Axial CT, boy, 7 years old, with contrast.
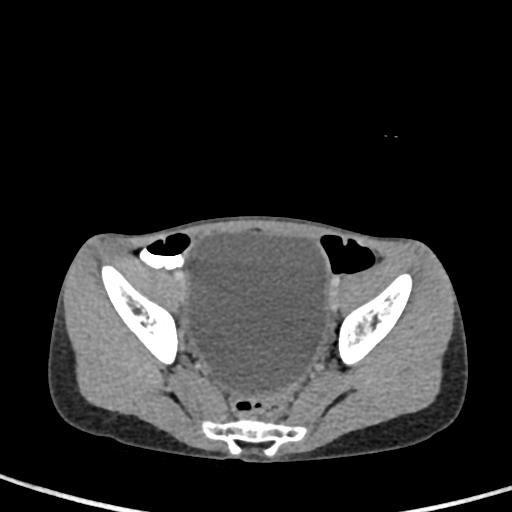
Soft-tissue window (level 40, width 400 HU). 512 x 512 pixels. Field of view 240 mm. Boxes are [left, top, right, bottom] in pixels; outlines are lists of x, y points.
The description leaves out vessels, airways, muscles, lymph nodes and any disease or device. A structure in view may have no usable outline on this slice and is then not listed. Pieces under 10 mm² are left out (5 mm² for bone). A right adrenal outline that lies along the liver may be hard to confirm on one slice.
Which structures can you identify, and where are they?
| Label | Position |
|---|---|
| Large intestine | [140, 232, 190, 269]; [320, 233, 377, 275] |
| Urinary bladder | outline 224,230 307,234 319,243 327,260 329,319 323,345 303,377 278,393 245,397 226,389 209,373 188,336 185,324 185,260 188,249 200,235 |
| Rectum | [230, 395, 284, 415] |
| Skeleton | outline 105,266 111,266 115,269 138,293 164,309 171,316 176,330 177,348 170,363 158,359 122,319 103,282 102,269; outline 242,420 261,422 276,426 281,425 292,429 301,427 305,429 305,433 298,440 290,440 281,443 271,455 268,455 265,451 276,442 274,439 252,441 234,438 232,441 240,451 238,453 232,453 225,440 214,439 207,436 203,428 205,422 222,425; outline 403,274 410,277 411,288 395,323 361,359 351,364 346,363 339,351 340,329 344,320 354,310 377,297 |
| Outer skin contour | outline 246,215 293,217 370,237 408,238 420,242 434,253 445,269 457,298 468,361 463,403 446,427 419,443 380,453 312,461 249,463 133,447 87,433 62,417 49,390 49,344 60,288 82,245 106,233 152,235 199,220 |